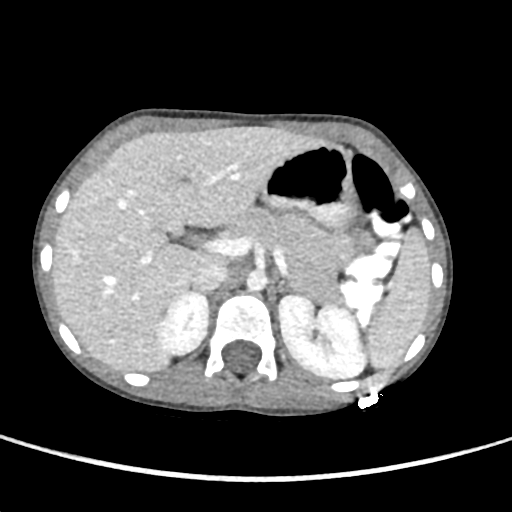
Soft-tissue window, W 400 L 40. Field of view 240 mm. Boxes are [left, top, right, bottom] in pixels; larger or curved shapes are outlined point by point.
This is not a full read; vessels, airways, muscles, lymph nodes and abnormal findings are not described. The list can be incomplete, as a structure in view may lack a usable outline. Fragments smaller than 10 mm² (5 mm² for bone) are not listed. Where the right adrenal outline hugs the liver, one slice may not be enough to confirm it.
CT, axial slice, female, 4 years old, with contrast.
On this slice:
Liver: outline 233,127 277,128 326,142 292,153 277,162 248,206 232,220 210,226 186,225 172,238 171,244 222,261 198,267 189,287 175,295 161,314 157,343 169,357 163,368 130,371 109,365 90,352 72,333 62,318 55,294 54,250 62,217 73,194 120,146 130,140 154,133 193,133
Right kidney: [159, 292, 208, 355]
Spinal canal: [227, 342, 258, 372]
Pancreas: [229, 209, 276, 249]; outline 288,254 294,256 318,273 330,279 335,285 343,301 343,305 328,302 316,302 301,293 293,291 289,284
Stomach: outline 330,141 343,146 348,154 357,207 357,220 352,227 345,231 330,231 305,215 260,202 266,180 279,163
Small intestine: outline 279,212 302,216 324,231 333,234 346,233 357,227 365,227 371,233 374,245 371,249 350,258 337,278 333,279 280,244 276,220
Left kidney: outline 291,295 308,300 316,314 318,310 331,305 354,317 366,356 365,366 359,374 346,379 325,377 305,369 294,359 282,339 279,315 280,301
Large intestine: outline 354,150 380,163 412,211 397,258 385,283 383,298 365,331 360,329 357,317 347,306 340,290 340,278 349,262 376,246 375,236 360,209 352,178 351,154
Spleen: outline 412,227 420,232 427,253 427,308 415,335 399,360 390,367 378,369 368,360 366,334 374,315 392,288 404,238
Bones: [40, 245, 51, 270]; [56, 191, 69, 211]; [60, 325, 79, 353]; [125, 373, 148, 385]; outline 236,296 255,298 267,310 274,341 274,379 270,379 266,374 258,371 258,364 262,357 261,348 253,341 242,338 229,341 222,347 223,366 211,375 206,375 211,352 210,342 216,330 218,313 227,300; [332, 381, 358, 391]; [400, 184, 414, 197]; [405, 335, 424, 360]; [422, 219, 433, 239]; [431, 264, 442, 286]
Skin surface: outline 150,108 256,114 336,114 363,120 380,130 430,193 443,219 451,249 452,283 447,314 434,345 422,363 407,378 369,404 287,417 155,407 122,397 80,372 56,344 40,309 32,270 36,223 52,186 75,155 112,121 130,112